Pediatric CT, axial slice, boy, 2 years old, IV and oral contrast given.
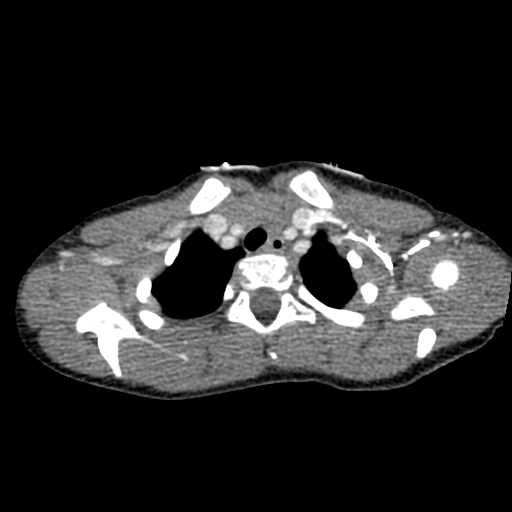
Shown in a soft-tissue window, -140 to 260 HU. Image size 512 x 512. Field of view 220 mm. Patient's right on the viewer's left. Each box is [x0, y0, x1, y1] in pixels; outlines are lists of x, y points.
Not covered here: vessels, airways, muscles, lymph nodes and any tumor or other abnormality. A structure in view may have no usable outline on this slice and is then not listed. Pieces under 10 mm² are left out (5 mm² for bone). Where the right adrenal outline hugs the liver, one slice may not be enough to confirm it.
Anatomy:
The vertebral canal is at [250, 289, 280, 321]. Right lung at outline 197,231 207,236 222,250 239,248 243,254 233,264 221,301 214,309 193,317 173,317 164,311 152,292 152,286 174,263 187,239. Left lung: [300, 234, 355, 307]. The esophagus is at [262, 235, 286, 252]. The bone is at outline 101,302 118,312 141,337 123,337 118,341 117,357 121,373 119,376 114,373 101,354 98,347 97,335 92,331 80,332 76,328 78,319; [136, 276, 150, 302]; [139, 310, 163, 329]; [164, 239, 179, 264]; outline 210,178 215,178 220,181 225,187 228,187 230,190 227,195 211,209 201,213 193,213 190,210 190,204 202,188 204,183; [225, 287, 231, 297]; outline 242,291 246,292 249,296 249,309 253,316 265,328 271,325 276,319 281,307 281,297 286,293 290,294 298,303 311,310 315,315 315,319 312,323 307,320 294,320 292,322 286,322 269,332 259,332 243,323 232,321 228,318 230,308; [239, 254, 291, 290]; outline 307,171 310,171 315,175 319,183 327,192 332,201 331,207 314,205 299,196 290,187 291,181 296,176; outline 301,286 315,299 329,308 337,310 348,310 360,314 363,316 361,324 355,327 342,325 335,322 299,296 298,290; [347, 250, 361, 268]; [360, 282, 377, 303]; [391, 296, 433, 319]; [417, 328, 436, 357]; [431, 260, 458, 289]. The body surface (skin) is at outline 286,161 332,164 406,190 467,222 510,251 510,305 493,335 474,351 415,382 394,389 352,391 311,383 282,383 189,399 141,397 85,383 49,368 25,346 15,320 20,282 36,257 82,219 106,206 164,188 207,166.